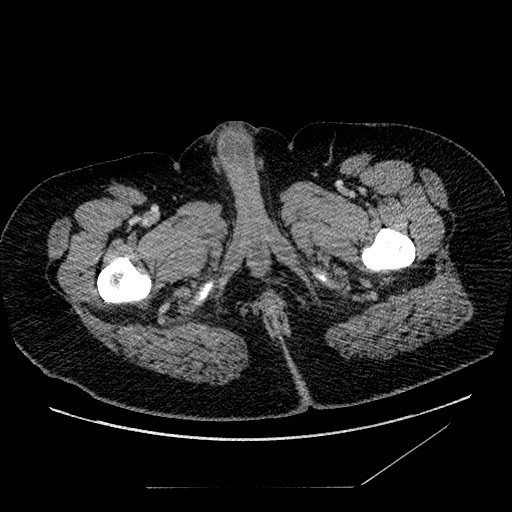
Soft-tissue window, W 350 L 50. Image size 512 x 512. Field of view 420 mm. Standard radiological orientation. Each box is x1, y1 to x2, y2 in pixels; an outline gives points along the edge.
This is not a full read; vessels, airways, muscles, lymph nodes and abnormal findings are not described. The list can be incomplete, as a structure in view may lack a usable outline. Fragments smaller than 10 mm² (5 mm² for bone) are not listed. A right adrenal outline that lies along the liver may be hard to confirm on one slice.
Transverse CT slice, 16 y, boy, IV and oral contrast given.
Structures:
The upper right femur is at x1=97 y1=257 x2=150 y2=302; area 11.7 cm². The upper left femur is at x1=362 y1=229 x2=414 y2=269; area 10.9 cm². Body surface (skin) at outline [234, 120, 270, 128, 286, 136, 315, 122, 405, 124, 440, 134, 478, 158, 497, 180, 510, 222, 510, 290, 490, 353, 449, 375, 378, 401, 341, 409, 310, 409, 290, 417, 264, 421, 206, 422, 145, 415, 98, 401, 78, 388, 42, 373, 16, 343, 1, 290, 1, 231, 19, 202, 42, 181, 68, 170, 142, 152, 177, 156, 197, 138, 224, 122].